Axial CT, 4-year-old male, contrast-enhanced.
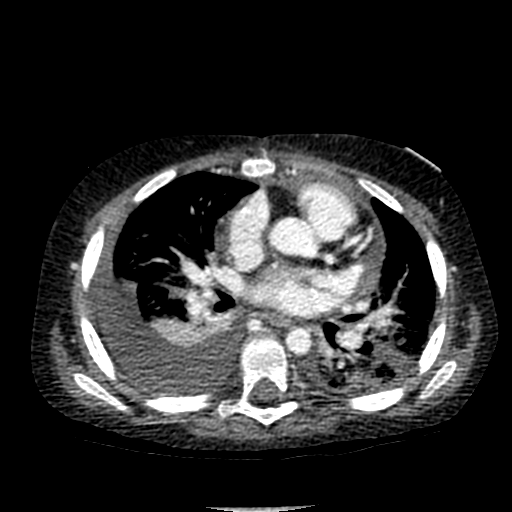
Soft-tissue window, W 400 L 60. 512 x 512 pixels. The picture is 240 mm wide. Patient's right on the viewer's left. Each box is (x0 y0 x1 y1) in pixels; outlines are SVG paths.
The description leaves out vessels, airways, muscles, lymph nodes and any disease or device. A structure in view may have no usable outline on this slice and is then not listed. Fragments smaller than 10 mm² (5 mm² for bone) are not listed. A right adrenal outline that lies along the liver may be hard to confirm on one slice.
On this slice:
The right lung is at outline M197 171L245 180L256 187L217 219L212 246L205 251L203 261L177 253V263L161 284L170 299L181 303L183 314L144 313L138 302L137 284L114 271L116 243L129 215L142 202L176 178Z. The heart is at outline M296 177L324 179L353 191L371 207L383 230V256L376 278L356 300L330 313L299 314L257 302L238 283L226 258L223 233L235 206L262 186Z. Vertebral canal at (254 380 277 401). Esophagus: (262 311 294 328). Left lung at outline M373 198L402 214L417 230L424 242L436 285L437 301L428 336L421 350L414 354L401 351L394 343L395 307L373 300L385 247L380 225L371 207Z. The bone is at outline M76 374H82L90 378L110 396L115 398L124 406V408L119 409L106 400L86 391L76 382Z; outline M100 231L103 234V244L101 251L93 273L89 278L87 285L84 286L82 283V261L84 254L92 237Z; outline M83 319H85L91 325L99 338L111 363L113 371L112 377H109L98 366L90 354L82 333Z; (135 170 175 200); (149 396 204 412); outline M242 399L250 406L259 409L278 408L282 404L289 402H294L297 406L289 413L267 424L239 411H235L226 417L222 416L219 412L218 408L224 400H229L231 404H234Z; (242 159 273 176); (242 339 286 395); (354 389 401 411); outline M361 180L369 182L382 189L400 205L401 209H394L381 199L373 195L360 183Z; outline M442 324L445 328L439 351L429 368L423 372L420 370V360L422 354L430 337L436 329Z; outline M447 362L455 363V368L450 376L428 397H422V393L426 386L436 375V373Z; outline M430 242L438 247L445 263V290L442 295L440 293V287L434 277L432 266L428 256L427 246Z. The body surface (skin) is at outline M311 132L353 134L410 149L435 165L459 198L485 270L497 319L496 338L489 358L459 409L435 425L378 439L299 449L214 452L177 449L124 437L68 417L52 406L40 391L32 371V325L46 241L60 208L80 180L114 154L157 138L184 134Z.